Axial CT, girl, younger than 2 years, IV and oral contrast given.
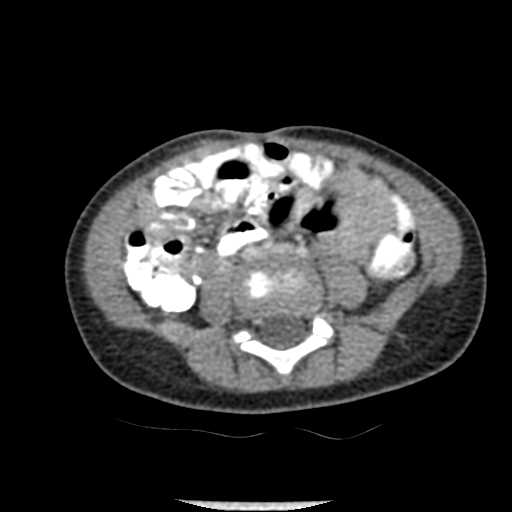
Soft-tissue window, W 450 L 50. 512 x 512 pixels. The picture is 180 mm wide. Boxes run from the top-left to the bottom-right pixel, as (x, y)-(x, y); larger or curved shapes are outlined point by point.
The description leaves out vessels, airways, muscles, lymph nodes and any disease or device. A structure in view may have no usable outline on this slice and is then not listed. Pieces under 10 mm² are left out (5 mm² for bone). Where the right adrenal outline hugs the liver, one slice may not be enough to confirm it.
Anatomy:
Small intestine: outline (265, 138) (279, 140) (301, 151) (320, 153) (331, 157) (335, 162) (335, 167) (330, 178) (322, 186) (316, 186) (300, 177) (266, 152) (262, 143) (262, 140)
Large intestine: outline (249, 143) (257, 144) (289, 173) (329, 195) (339, 212) (336, 227) (323, 237) (257, 239) (223, 255) (214, 251) (205, 235) (186, 247) (182, 260) (183, 269) (198, 279) (192, 303) (175, 311) (159, 309) (136, 294) (122, 272) (123, 237) (144, 194) (159, 174); outline (396, 194) (400, 194) (405, 199) (413, 218) (418, 241) (417, 257) (411, 269) (402, 277) (393, 281) (378, 283) (366, 276) (366, 268) (383, 238) (394, 229) (395, 218) (391, 199)
Skeleton: outline (317, 318) (322, 319) (331, 328) (332, 334) (325, 344) (301, 356) (286, 374) (280, 373) (263, 357) (242, 349) (240, 347) (241, 343) (234, 339) (236, 334) (244, 331) (250, 335) (250, 340) (255, 340) (274, 350) (287, 350) (300, 345) (313, 333) (313, 322); (250, 274)-(264, 294)
Outer skin contour: outline (308, 125) (353, 132) (399, 152) (444, 183) (467, 208) (483, 245) (486, 292) (481, 319) (464, 351) (441, 371) (396, 390) (338, 405) (274, 414) (233, 414) (181, 407) (133, 391) (114, 380) (86, 348) (74, 322) (65, 287) (68, 243) (90, 199) (128, 163) (179, 136) (213, 129) (268, 132)